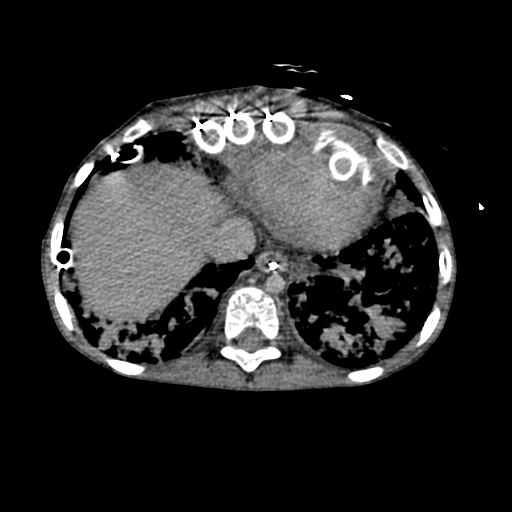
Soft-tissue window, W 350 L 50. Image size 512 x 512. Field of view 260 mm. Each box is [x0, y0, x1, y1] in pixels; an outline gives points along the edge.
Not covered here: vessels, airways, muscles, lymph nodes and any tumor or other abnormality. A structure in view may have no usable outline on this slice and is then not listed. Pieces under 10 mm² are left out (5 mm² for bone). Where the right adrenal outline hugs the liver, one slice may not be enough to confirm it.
Transverse CT slice, 6-year-old male, contrast-enhanced.
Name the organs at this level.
Spinal canal, right lung, left lung, heart, esophagus and liver.
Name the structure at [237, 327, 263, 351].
Spinal canal.
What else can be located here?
- Right lung: [69, 294, 77, 305]; [76, 187, 84, 200]; [76, 309, 98, 343]; [95, 158, 121, 171]; [142, 132, 188, 161]; [143, 352, 156, 362]; outline 197,295 203,295 217,303 211,322 209,325 204,326 179,351 177,356 169,359 163,359 161,354 165,346 166,333 174,330 179,325 178,320 174,316 168,315 169,308 173,303 180,302 185,314 184,316 191,321 195,317 193,299; outline 242,260 246,261 246,268 241,270 234,281 223,291 220,291 213,286 202,286 194,283 194,280 198,275 210,265 213,265 218,268 222,265 231,264
- Left lung: outline 400,171 407,174 417,187 436,238 436,300 417,334 392,357 359,369 332,366 299,336 286,307 286,292 292,282 308,274 315,255 337,251 356,238 380,213 392,214 403,209 406,200 395,183 with a hole 374,307 380,308 390,320 389,329 383,334 370,323 369,311
- Heart: outline 273,111 348,126 362,133 379,155 385,174 379,210 365,232 347,245 317,255 303,255 288,248 266,224 231,164 203,139 204,133 226,114
- Esophagus: [257, 250, 288, 274]
- Liver: outline 144,161 182,162 208,176 251,223 257,243 254,251 242,260 204,264 157,318 144,323 109,321 94,315 82,299 72,254 70,223 92,180
- Bones: [51, 223, 62, 261]; [55, 293, 72, 329]; [75, 164, 92, 185]; [108, 360, 143, 374]; [124, 120, 150, 141]; outline 227,346 235,350 241,349 249,354 252,354 261,349 273,347 280,354 275,358 263,359 254,369 248,371 244,369 235,359 231,359 222,354 222,349; [226, 288, 277, 338]; [349, 367, 382, 381]; outline 380,136 386,141 394,144 403,154 407,161 407,166 405,168 396,165 386,156 385,153 379,147 379,144 382,142 380,139 378,139; [418, 309, 439, 344]; [423, 193, 441, 224]; [439, 250, 451, 282]
- Skin surface: outline 240,86 295,86 377,118 391,128 425,174 449,225 455,256 455,281 449,308 437,337 420,357 403,369 362,385 319,389 238,391 177,385 112,372 76,349 58,329 43,284 42,245 75,170 108,135 144,106 165,98